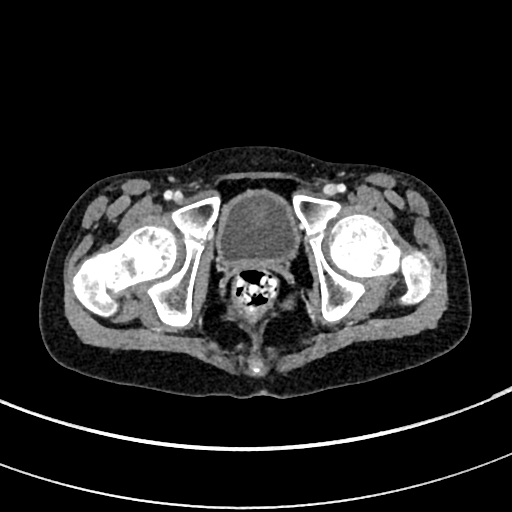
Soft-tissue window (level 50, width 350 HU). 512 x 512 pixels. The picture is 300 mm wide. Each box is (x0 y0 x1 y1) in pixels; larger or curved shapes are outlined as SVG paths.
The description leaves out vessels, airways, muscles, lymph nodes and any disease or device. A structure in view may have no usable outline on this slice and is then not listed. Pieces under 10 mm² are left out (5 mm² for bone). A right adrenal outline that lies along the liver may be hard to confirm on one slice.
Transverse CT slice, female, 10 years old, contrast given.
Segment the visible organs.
[{"structure": "urinary bladder", "location": ["outline M260 188L274 192L288 202L297 227V251L286 261L226 266L220 261L216 248L222 208L238 194Z"]},
{"structure": "rectum", "location": ["(231 268 279 323)"]},
{"structure": "right proximal femur", "location": ["outline M147 226L165 228L173 236L175 258L170 270L162 276L138 281L119 290L107 287L105 293L117 305L111 315H101L89 309L76 295L74 276L89 258L111 252L124 243L134 231Z"]},
{"structure": "left proximal femur", "location": ["outline M353 214L366 215L380 224L402 258L412 251H418L425 256L431 273L429 289L421 301L415 304L398 302L408 289L401 270L362 277L350 274L334 262L330 252L332 229L339 220Z"]},
{"structure": "other bones", "location": ["outline M211 197L218 198L219 207L217 216L206 236L197 240L202 250L191 292V317L184 325H170L160 318L148 292L156 284L167 281L177 273L185 262V236L172 216L185 206Z", "outline M296 196H309L338 204V211L326 222L321 231V252L326 263L337 274L347 280L357 282L363 287L362 294L350 309L343 316L332 321L326 319L322 314L320 280L310 243L318 234H309L303 227L294 208Z"]},
{"structure": "skin surface", "location": ["outline M232 146H277L330 162L385 166L424 182L445 205L465 256L471 292V319L463 338L444 355L408 371L360 385L290 399L171 395L101 381L60 364L48 352L40 335L38 304L50 248L72 205L103 178L133 170L177 166Z"]}]